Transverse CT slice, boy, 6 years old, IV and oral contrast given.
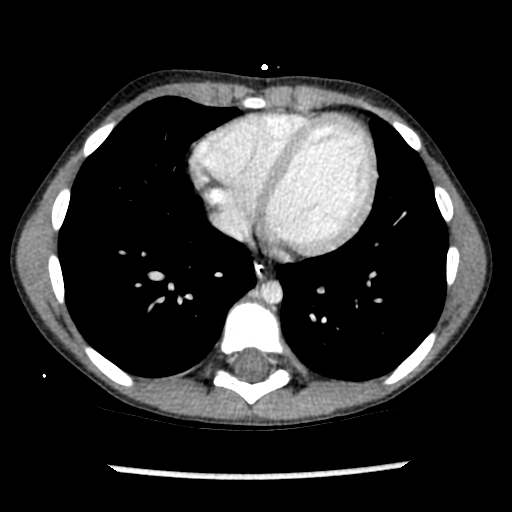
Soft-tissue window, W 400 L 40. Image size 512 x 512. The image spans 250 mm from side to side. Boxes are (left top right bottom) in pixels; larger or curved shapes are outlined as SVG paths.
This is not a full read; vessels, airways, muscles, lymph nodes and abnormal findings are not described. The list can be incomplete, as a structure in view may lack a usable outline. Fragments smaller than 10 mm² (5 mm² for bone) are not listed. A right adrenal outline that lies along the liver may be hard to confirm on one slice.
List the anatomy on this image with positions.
| Structure | Location |
|---|---|
| Right lung | outline M166 96L184 98L207 108L236 110L232 117L203 132L187 146L181 166L208 226L248 252L255 284L229 306L215 342L196 363L176 373L152 377L123 369L91 345L82 334L66 302L58 239L68 213L72 187L88 157L137 108Z with a hole M149 269L166 273L176 284V289L169 292L165 281L151 282L145 276Z with a hole M178 291H190L194 298L179 306L175 302Z with a hole M158 295H164L165 302L147 314L146 306Z |
| Heart | outline M258 112L298 115L347 113L355 116L369 134L375 160L369 206L358 226L333 247L313 255L280 259L265 247L242 241L227 232L202 205L190 178L189 166L194 148L207 134L230 120Z |
| Vertebral canal | (234 349 268 382) |
| Esophagus | (254 258 273 278) |
| Left lung | outline M374 120L383 121L403 139L417 154L429 177L433 198L447 231L445 296L431 330L394 367L368 379H340L309 367L287 341L282 329L284 288L278 273L285 264H299L336 251L350 241L368 219L380 178L370 126Z with a hole M405 209L408 214L392 227V223Z with a hole M372 269L378 275L372 286L367 288L363 282Z with a hole M325 281L328 282L326 292L319 296L315 288Z with a hole M310 311L319 318L326 315L328 320L324 324L318 321L313 324L307 317Z |
| Bone | (48 256 63 301); (52 190 69 228); (84 124 112 154); outline M88 349H91L98 353L123 372L130 380L129 385L118 383L107 376L90 359L86 351Z; outline M278 370H283L287 373V382L280 387L265 393L252 403H249L232 389L216 385L214 382V379L219 372H224L239 381L249 384H256L264 382Z; (222 303 281 353); (244 98 265 107); outline M431 334L434 336V339L429 351L423 359L403 377L393 383H388L387 380L398 367Z; (394 122 420 149); (435 187 452 220); (447 248 458 283) |
| Body surface (skin) | outline M178 69L250 76H319L357 82L389 96L424 129L475 207L487 233L492 259L489 286L479 310L456 345L434 368L392 399L359 413L315 425L264 429L174 419L130 406L100 387L47 341L26 311L11 272L10 252L18 222L62 152L116 92L145 74Z |